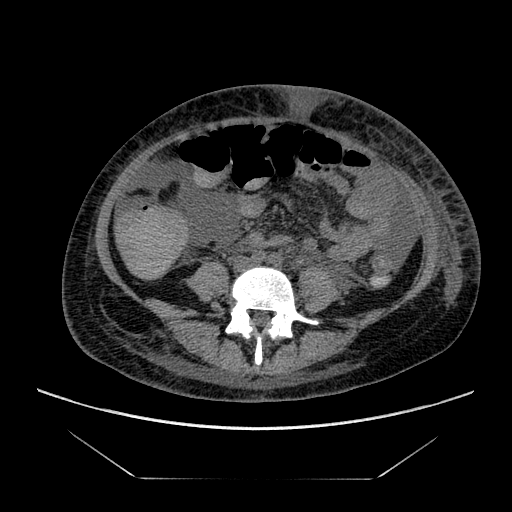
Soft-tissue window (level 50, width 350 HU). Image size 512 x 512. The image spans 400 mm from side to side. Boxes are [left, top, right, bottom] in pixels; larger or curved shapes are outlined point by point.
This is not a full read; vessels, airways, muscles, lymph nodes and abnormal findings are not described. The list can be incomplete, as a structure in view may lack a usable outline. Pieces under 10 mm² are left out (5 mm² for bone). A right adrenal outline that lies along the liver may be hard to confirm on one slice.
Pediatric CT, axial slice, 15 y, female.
On this slice:
- Small bowel: outline 241,194 255,194 262,197 265,204 263,209 257,216 245,216 241,213 238,206 238,198; outline 253,231 260,232 268,240 277,233 283,233 286,234 291,239 291,241 270,248 253,247 249,244 248,241 248,234; outline 305,128 328,134 374,157 392,173 399,185 400,202 389,213 387,238 357,259 336,261 329,258 326,250 335,242 324,238 318,232 318,225 324,218 336,232 342,220 361,224 367,220 350,214 346,210 345,198 324,181 316,185 294,177 299,166 298,154 304,145; outline 308,237 314,238 318,241 316,249 311,252 306,252 301,247 302,240
- Large bowel: outline 148,202 175,208 184,216 188,225 188,237 182,252 172,267 158,279 138,278 129,271 120,255 112,225 114,219 124,210; outline 240,122 300,125 303,143 296,154 295,172 284,178 274,177 256,191 243,191 229,178 207,188 196,185 191,178 192,168 177,154 178,143 214,126; outline 379,255 388,256 392,260 393,276 391,281 385,287 377,289 370,285 369,280 372,258
- Bone: outline 254,268 270,268 284,275 291,288 296,312 314,323 295,319 290,325 290,336 272,336 269,330 276,313 272,309 251,307 246,311 251,327 248,336 238,331 229,333 226,329 232,319 232,310 237,303 232,292 234,284 242,274; [256, 339, 261, 363]
- Body surface (skin): outline 253,84 324,88 362,100 407,127 445,168 473,219 481,260 473,310 460,334 446,349 393,377 336,395 297,401 236,403 194,399 144,385 95,360 74,340 62,306 64,258 80,207 101,170 132,136 179,104 216,90